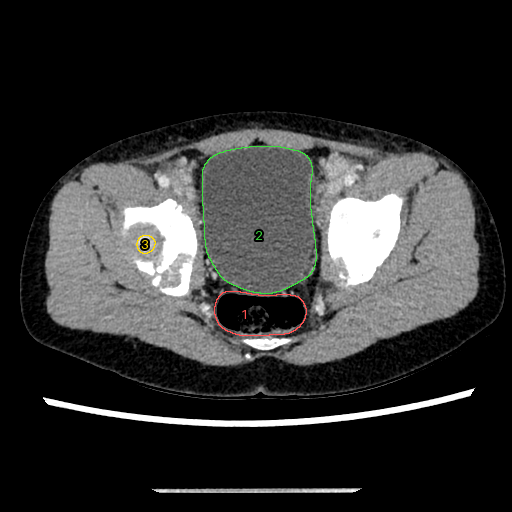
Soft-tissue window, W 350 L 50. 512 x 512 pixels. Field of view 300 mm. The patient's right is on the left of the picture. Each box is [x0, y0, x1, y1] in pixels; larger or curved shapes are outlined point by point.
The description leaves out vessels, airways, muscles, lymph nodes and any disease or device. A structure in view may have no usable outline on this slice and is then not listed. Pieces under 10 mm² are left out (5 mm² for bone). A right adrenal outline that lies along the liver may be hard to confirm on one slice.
Axial CT, boy, 9 years old, contrast-enhanced.
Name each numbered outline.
1: rectum
2: bladder
3: upper right femur
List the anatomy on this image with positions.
The upper right femur is at [136, 235, 155, 253]; area 1.0 cm². Bladder at outline 249,146 280,146 298,150 307,155 312,166 310,208 315,265 304,279 272,293 249,291 224,280 205,247 204,164 219,152; area 50.5 cm². The rectum is at outline 225,291 298,296 306,308 305,318 299,327 289,333 269,335 232,333 218,324 214,314 216,299; area 12.1 cm². Remaining bones: outline 168,199 181,206 181,212 191,220 195,231 196,251 193,257 186,253 179,253 166,269 160,273 156,271 151,275 139,269 136,261 150,262 155,269 162,262 163,245 166,239 153,223 147,221 138,221 126,228 124,226 124,211 127,208 134,207 153,207; [152, 276, 160, 285]; outline 189,260 191,260 191,273 189,276 187,291 182,295 171,295 165,293 162,289 174,288 180,284 180,269 182,265; [245, 338, 288, 349]; outline 389,194 401,199 399,231 395,243 368,280 349,284 344,261 341,257 333,258 328,249 332,209 345,198 373,202. Body surface (skin): outline 257,110 308,114 385,130 421,142 460,167 487,203 501,244 505,294 494,321 452,354 406,377 356,393 320,398 259,396 203,399 176,395 132,383 40,344 30,334 22,317 20,270 30,225 51,187 77,163 118,140 195,118.